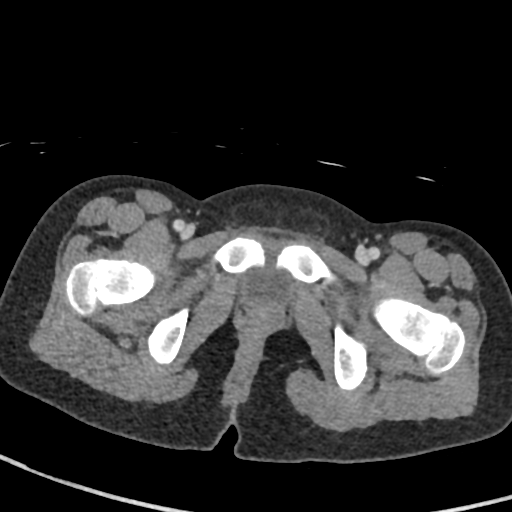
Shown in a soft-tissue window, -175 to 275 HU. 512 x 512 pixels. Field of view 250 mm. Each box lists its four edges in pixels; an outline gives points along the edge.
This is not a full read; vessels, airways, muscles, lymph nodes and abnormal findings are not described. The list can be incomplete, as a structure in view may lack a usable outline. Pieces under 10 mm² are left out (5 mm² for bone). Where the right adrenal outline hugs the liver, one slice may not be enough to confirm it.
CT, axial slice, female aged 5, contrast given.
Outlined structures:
Right proximal femur at outline (94, 260) (124, 260) (140, 263) (152, 273) (153, 283) (145, 294) (131, 301) (104, 304) (97, 297) (93, 309) (82, 313) (76, 310) (70, 302) (66, 283) (71, 270) (76, 265); 8.3 cm². The urinary bladder is at left=241, top=268, right=293, bottom=306; 4.1 cm². The rectum is at left=243, top=327, right=260, bottom=350. Uterus and cervix at left=246, top=308, right=279, bottom=327; 1.4 cm². The left proximal femur is at outline (382, 299) (405, 300) (456, 323) (463, 333) (463, 346) (456, 362) (439, 373) (429, 370) (425, 363) (426, 355) (419, 355) (396, 341) (378, 322) (373, 308); 9.5 cm². The other bones are at left=148, top=310, right=187, bottom=363; left=215, top=238, right=263, bottom=271; left=278, top=246, right=330, bottom=281; left=334, top=328, right=366, bottom=389. The skin surface is at outline (106, 175) (152, 178) (201, 196) (252, 184) (291, 186) (327, 196) (373, 220) (431, 221) (467, 234) (485, 249) (510, 280) (510, 427) (481, 441) (398, 460) (354, 465) (268, 463) (245, 459) (228, 443) (202, 451) (187, 451) (127, 439) (82, 423) (2, 383) (1, 284) (45, 211) (74, 186).